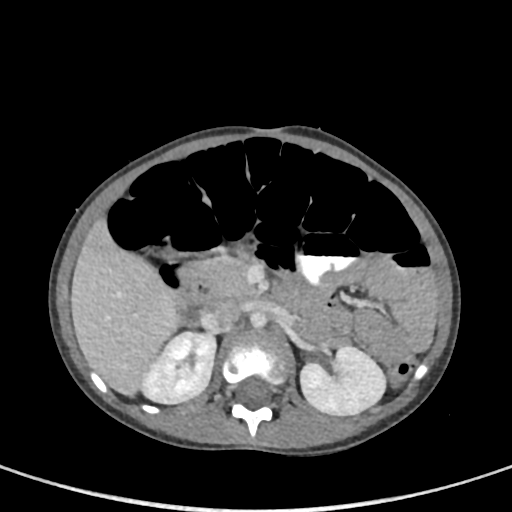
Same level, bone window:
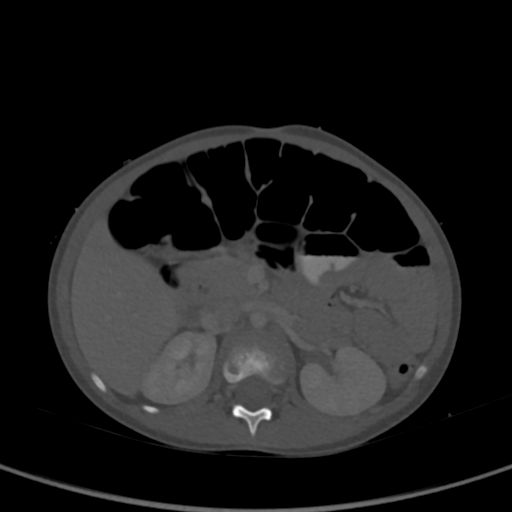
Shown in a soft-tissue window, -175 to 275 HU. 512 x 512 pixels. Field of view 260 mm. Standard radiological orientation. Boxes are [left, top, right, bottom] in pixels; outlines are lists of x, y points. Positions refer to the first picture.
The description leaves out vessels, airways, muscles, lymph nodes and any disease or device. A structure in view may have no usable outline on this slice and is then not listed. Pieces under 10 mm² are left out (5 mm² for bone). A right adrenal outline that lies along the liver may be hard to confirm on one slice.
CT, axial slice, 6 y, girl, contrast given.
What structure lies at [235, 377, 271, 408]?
Spinal canal.
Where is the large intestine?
Outline 253,135 270,135 299,142 343,158 373,174 403,202 421,232 421,241 398,252 369,253 344,233 307,231 297,225 268,221 260,221 238,241 227,241 215,249 189,254 138,254 118,246 110,237 106,227 107,210 143,170 167,158; [388, 355, 417, 389].
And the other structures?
Liver: outline 101,216 105,232 117,248 153,267 157,279 170,295 175,311 175,332 155,353 141,376 138,390 132,395 114,389 89,364 78,343 72,320 71,289 76,265 92,226
Right kidney: outline 185,332 202,332 215,339 216,347 209,381 200,393 185,401 169,404 153,401 142,390 144,375 160,351 171,340
Duodenum: [157, 260, 211, 326]
Pancreas: [192, 253, 257, 300]
Small intestine: outline 260,223 292,226 306,233 340,234 369,255 398,254 425,245 431,258 437,296 434,331 428,347 422,352 403,353 390,364 384,364 356,344 328,347 303,339 289,312 267,299 275,278 246,247 248,237
Left kidney: outline 342,346 355,347 374,360 384,373 386,384 381,397 367,409 349,415 334,415 317,409 307,400 299,377 301,369 308,363 316,363 329,375 337,377 340,374 340,367 336,353
Bones: [92, 374, 105, 390]; [145, 406, 156, 413]; [224, 347, 273, 383]; outline 237,404 243,406 250,411 255,411 261,408 268,408 271,412 271,416 268,419 260,421 257,425 255,432 251,433 246,421 241,417 234,416 232,413 233,407; [416, 366, 425, 376]
Skin surface: outline 292,126 321,130 358,150 406,187 438,224 453,256 460,291 457,336 447,366 430,394 409,415 364,443 335,453 284,456 245,449 193,451 164,444 128,427 99,408 81,390 64,364 53,336 48,308 50,271 60,239 78,207 93,190 125,165 169,142 211,128 238,127 269,132